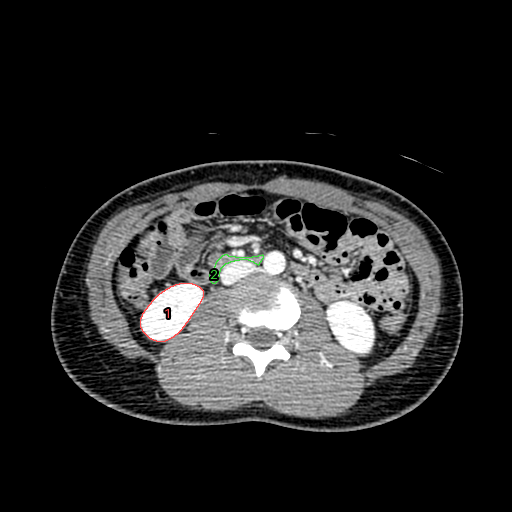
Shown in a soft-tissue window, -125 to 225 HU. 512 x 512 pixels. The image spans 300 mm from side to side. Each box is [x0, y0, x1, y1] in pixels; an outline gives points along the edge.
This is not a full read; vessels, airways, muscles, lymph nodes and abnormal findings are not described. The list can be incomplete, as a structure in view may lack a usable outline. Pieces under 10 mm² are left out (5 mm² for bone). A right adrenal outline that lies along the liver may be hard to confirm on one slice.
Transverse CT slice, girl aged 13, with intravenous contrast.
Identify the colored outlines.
1: right kidney
2: duodenum
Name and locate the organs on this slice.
Duodenum: outline 224,254 236,257 251,257 262,254 263,258 258,265 247,259 240,259 226,263 220,269 218,280 215,283 212,283 209,278 209,272 214,267 216,261; 1.7 cm²
Small intestine: outline 234,192 264,196 267,199 265,211 256,215 195,220 182,225 187,237 203,236 207,240 195,262 200,267 204,269 207,266 206,258 212,251 222,252 207,271 209,283 201,285 187,281 174,267 163,279 154,278 150,273 148,260 140,256 135,248 144,229 162,216 214,196; outline 285,196 358,214 378,224 403,256 409,286 406,308 379,312 346,297 325,304 304,277 289,273 286,266 292,260 324,273 335,282 344,282 358,262 359,250 356,248 345,263 330,265 294,241 287,233 285,223 276,220 271,213 273,204; 50.5 cm²
Large intestine: outline 127,246 132,248 140,258 147,262 148,273 152,280 149,301 141,309 136,309 125,303 117,290 117,259 121,251; outline 396,312 404,312 406,314 406,319 401,330 394,334 384,333 381,331 378,327 378,319 384,315; 7.8 cm²
Right kidney: outline 179,283 192,283 199,286 203,290 203,297 188,321 177,334 165,341 153,340 140,327 142,313 159,293; 8.5 cm²
Left kidney: outline 338,300 348,300 358,305 373,321 375,332 374,346 372,352 367,357 358,356 348,350 332,333 326,319 326,309 331,303; 7.0 cm²
Bones: outline 239,342 247,343 254,349 259,351 268,350 276,343 279,343 284,347 289,354 289,357 286,360 279,358 272,359 266,365 263,373 258,376 256,375 253,362 247,356 234,354 232,349; outline 261,284 281,285 288,289 300,313 292,326 287,329 269,328 264,325 248,326 238,319 236,307 238,299 248,288
Skin surface: outline 218,160 295,160 336,168 392,188 416,204 437,225 459,269 463,328 449,371 420,405 392,421 368,428 290,428 258,420 224,425 169,425 111,409 86,394 70,379 54,350 50,316 58,273 81,226 101,204 141,180